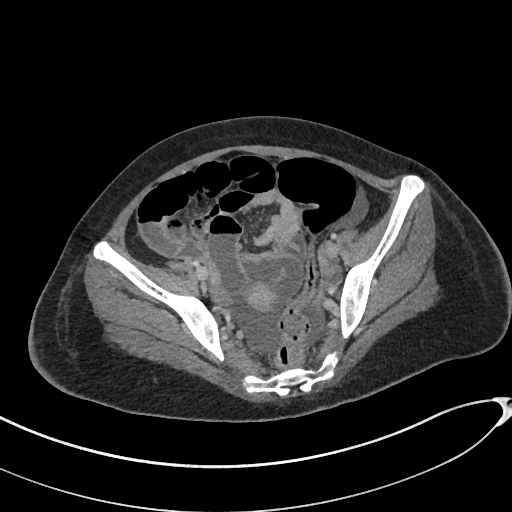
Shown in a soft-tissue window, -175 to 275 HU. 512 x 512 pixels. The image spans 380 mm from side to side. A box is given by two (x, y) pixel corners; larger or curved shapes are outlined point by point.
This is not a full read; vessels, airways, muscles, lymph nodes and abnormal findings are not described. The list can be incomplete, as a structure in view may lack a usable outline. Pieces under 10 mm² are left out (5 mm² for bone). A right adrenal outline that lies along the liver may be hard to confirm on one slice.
Axial CT, girl aged 15, with contrast.
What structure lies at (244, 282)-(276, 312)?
Uterus and cervix.
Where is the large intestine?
Outline (299, 156) (322, 158) (351, 171) (365, 188) (369, 208) (356, 225) (330, 229) (317, 239) (314, 257) (318, 281) (303, 313) (310, 323) (309, 334) (303, 344) (303, 362) (297, 367) (282, 368) (275, 360) (281, 338) (278, 320) (286, 304) (302, 289) (308, 234) (298, 218) (297, 204) (276, 188) (276, 164) (281, 159).
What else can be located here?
Small intestine: outline (242, 154) (260, 155) (273, 161) (276, 191) (297, 208) (296, 218) (303, 231) (305, 255) (301, 284) (291, 298) (283, 300) (270, 283) (254, 280) (243, 289) (239, 304) (228, 309) (215, 304) (210, 298) (209, 274) (203, 262) (200, 259) (170, 258) (150, 248) (138, 233) (135, 214) (141, 198) (160, 181) (208, 160) (226, 160)
Skeleton: outline (100, 242) (107, 243) (148, 279) (166, 291) (176, 295) (197, 298) (211, 314) (217, 325) (223, 359) (218, 358) (194, 337) (181, 316) (173, 308) (140, 289) (107, 261) (97, 258) (94, 255) (94, 248); outline (334, 353) (337, 359) (335, 363) (335, 373) (328, 378) (315, 381) (308, 391) (304, 391) (300, 388) (307, 382) (306, 379) (295, 385) (290, 385) (288, 387) (289, 391) (285, 395) (280, 395) (275, 391) (249, 392) (244, 386) (245, 378) (247, 376) (254, 376) (261, 380) (269, 380) (274, 376) (288, 370) (302, 369) (306, 371) (320, 362) (322, 363) (329, 354); outline (407, 176) (419, 178) (423, 183) (423, 188) (411, 201) (395, 239) (373, 273) (366, 306) (359, 322) (348, 336) (344, 337) (341, 327) (340, 300) (346, 276) (354, 266) (366, 261) (376, 250) (388, 227) (402, 180)
Outer skin contour: outline (251, 116) (296, 118) (337, 128) (410, 158) (435, 173) (477, 217) (510, 272) (511, 320) (501, 339) (482, 353) (445, 361) (368, 397) (276, 421) (193, 421) (137, 415) (75, 397) (47, 381) (30, 358) (30, 324) (38, 299) (71, 233) (86, 211) (134, 159) (158, 142) (203, 124)